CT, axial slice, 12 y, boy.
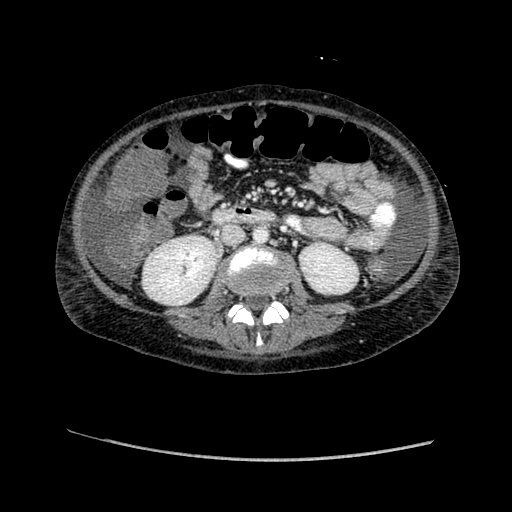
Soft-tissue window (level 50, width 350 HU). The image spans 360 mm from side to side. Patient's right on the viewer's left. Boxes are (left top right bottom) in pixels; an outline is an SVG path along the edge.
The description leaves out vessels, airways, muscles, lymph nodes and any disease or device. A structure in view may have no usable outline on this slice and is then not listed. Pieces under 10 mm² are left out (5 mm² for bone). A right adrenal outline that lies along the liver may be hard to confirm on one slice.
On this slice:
- Large intestine: outline M160 124L167 129L170 140L165 150L169 156L168 185L185 194L187 207L174 220L175 233L151 247L133 269L127 270L114 262L104 246L106 233L124 217L121 211L104 204V193L114 165L127 145L144 131Z; outline M254 104L285 105L353 122L367 132L370 157L360 163L241 159L219 151L210 143L194 144L180 131V124L196 114Z; (364 255 388 282)
- Right kidney: outline M187 234H197L214 243L218 251L217 265L208 285L189 303L180 306L162 305L144 292L141 284L142 266L156 247Z
- Small intestine: outline M194 146H203L211 151L207 180L213 185V190L221 194L223 197L216 201L209 209L205 210L198 209L192 204L189 192V186L194 177L195 168L190 165L188 158Z; outline M224 154H229L236 159L247 161L249 165L245 169H239L228 163L223 157Z; outline M370 160L380 177L389 181L394 194L391 200L395 211L394 221L380 249L373 252L358 249L329 239L307 236L289 226L285 215L293 213L334 215L349 229L363 227L366 219L339 203L329 187L320 196L302 184L309 180V168L314 163L355 165Z
- Duodenum: (211 205 276 225)
- Left kidney: outline M317 241L328 242L340 248L356 264L359 270V280L348 293L337 296L323 295L315 291L306 281L298 262V254L308 245Z
- Bones: (228 305 253 324); outline M246 249H255L257 252H262L264 254V258L259 259L261 256L257 254L252 257L251 261L247 265H244L237 270L232 269L231 261L234 256Z; (263 302 288 324)
- Skin surface: outline M250 84L306 88L348 99L389 121L426 159L443 189L451 215L459 251V275L449 301L424 329L356 363L291 373L240 375L195 369L146 355L88 333L70 319L56 285V245L70 188L89 157L118 129L159 104L183 96Z